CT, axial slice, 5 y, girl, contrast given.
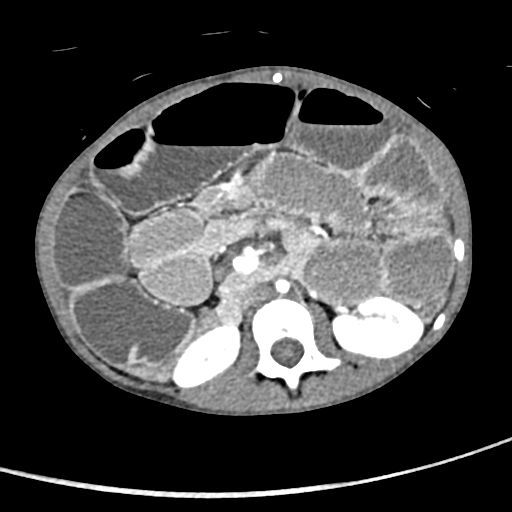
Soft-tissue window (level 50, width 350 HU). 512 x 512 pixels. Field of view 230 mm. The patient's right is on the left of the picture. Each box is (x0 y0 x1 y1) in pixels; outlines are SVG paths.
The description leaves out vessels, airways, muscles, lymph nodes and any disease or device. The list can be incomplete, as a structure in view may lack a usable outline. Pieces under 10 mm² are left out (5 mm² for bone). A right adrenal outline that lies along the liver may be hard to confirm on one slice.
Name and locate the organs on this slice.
The small intestine is at outline M224 80L336 87L357 94L381 109L400 131L417 142L442 184L453 245L451 278L439 294L420 305H411L384 293L349 305L331 304L318 298L296 278L298 252L287 249L281 234L261 222L246 235L224 243L214 251L211 290L191 308L192 326L179 347L154 363L113 366L98 356L81 337L71 316L68 295L54 272L51 236L57 209L67 192L89 175L91 157L106 142L156 110Z. The large intestine is at outline M202 308L212 310L217 323L201 333L183 349L173 365L166 381L162 383H157L136 375L126 373L124 371L125 368L130 367L152 366L171 357L189 339L198 322L199 311Z; (417 291 449 322). Right kidney at outline M223 326H230L238 331L239 345L234 360L221 372L197 385L183 387L176 384L172 375L185 350L204 334Z. Duodenum at outline M293 252L296 253V258L293 267L289 272L265 281L249 285L242 291L240 300L241 318L237 323L226 324L219 320L218 305L223 293L228 288L236 284H242L251 280Z. The pancreas is at (224 270 261 285). Spinal canal: outline M282 338H291L297 341L300 345L301 355L297 361L293 363H281L275 359L272 353V348L274 343Z. Left kidney at outline M374 297L392 299L420 319L423 326L421 335L405 351L393 356L375 357L349 351L337 340L333 331L334 319L343 314L364 318L365 316L358 310V305Z. The skeleton is at outline M277 299H287L302 305L311 318L313 339L318 351L326 358L339 360V363L331 369L302 372L295 387H290L282 377H268L256 368L260 352L252 328L254 316L266 304Z with a hole M286 335L299 340L304 347L303 356L292 368L278 364L269 353L271 345Z; (434 314 444 329); (454 239 464 260). Outer skin contour at outline M269 66L310 70L382 98L413 115L442 141L461 172L471 212L472 266L463 303L439 341L406 370L365 395L330 407L279 415H216L167 405L123 390L97 374L74 353L52 318L38 279L34 251L42 205L71 162L140 103L185 84L226 78L245 70Z.